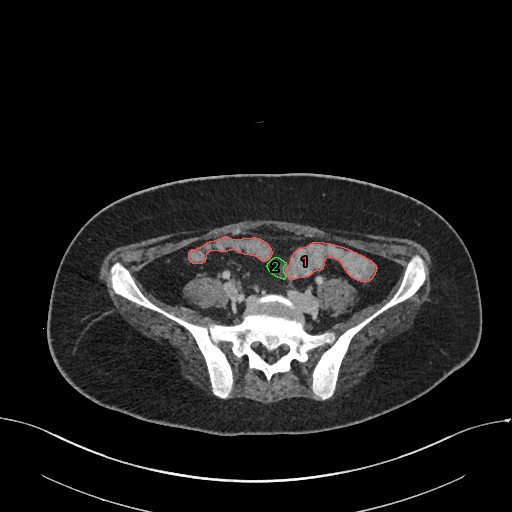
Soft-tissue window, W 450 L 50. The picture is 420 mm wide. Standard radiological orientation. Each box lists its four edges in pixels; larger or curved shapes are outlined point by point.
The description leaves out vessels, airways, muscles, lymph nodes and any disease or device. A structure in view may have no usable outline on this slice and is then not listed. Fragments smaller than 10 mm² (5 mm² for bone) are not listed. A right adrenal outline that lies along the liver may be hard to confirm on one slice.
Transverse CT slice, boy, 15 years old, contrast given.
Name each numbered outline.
1: large bowel
2: bladder
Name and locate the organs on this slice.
Large bowel: outline (224, 236) (232, 239) (252, 237) (259, 238) (269, 245) (272, 254) (269, 259) (266, 261) (262, 261) (254, 255) (244, 254) (235, 249) (230, 249) (227, 251) (211, 250) (206, 254) (204, 262) (190, 262) (188, 259) (188, 252) (191, 249) (194, 250) (209, 241) (216, 240); outline (312, 242) (334, 244) (364, 256) (376, 265) (375, 274) (369, 281) (357, 280) (346, 272) (337, 259) (327, 257) (322, 269) (316, 270) (308, 276) (289, 279) (286, 274) (286, 267) (289, 264) (291, 256) (297, 249) (305, 247). The bladder is at outline (274, 257) (278, 257) (286, 262) (286, 264) (283, 267) (283, 271) (285, 274) (284, 279) (272, 274) (266, 266) (267, 263). The bone is at outline (116, 264) (119, 264) (128, 272) (141, 294) (151, 304) (176, 318) (192, 325) (204, 327) (207, 330) (210, 341) (224, 355) (231, 370) (231, 386) (225, 397) (217, 395) (214, 392) (206, 360) (196, 339) (185, 326) (163, 313) (128, 299) (115, 291) (112, 283) (113, 274) (111, 270); outline (250, 315) (294, 320) (300, 323) (302, 329) (311, 336) (321, 336) (329, 332) (333, 333) (335, 338) (331, 343) (324, 341) (308, 349) (305, 352) (306, 360) (300, 361) (294, 358) (290, 361) (288, 370) (273, 373) (268, 379) (261, 369) (250, 367) (249, 358) (245, 353) (240, 356) (234, 353) (231, 341) (224, 339) (215, 341) (210, 332) (210, 328) (214, 326) (239, 325) with a hole (256, 340) (261, 341) (270, 349) (280, 343) (286, 343) (290, 347) (290, 351) (270, 366) (250, 348) (251, 342); outline (269, 295) (275, 295) (285, 298) (291, 303) (291, 306) (286, 305) (277, 300) (267, 302) (260, 301) (261, 298); outline (416, 257) (421, 260) (423, 266) (425, 275) (422, 283) (412, 295) (380, 312) (351, 337) (339, 365) (332, 393) (322, 398) (315, 392) (313, 386) (313, 373) (321, 357) (341, 335) (372, 316) (394, 297) (400, 288) (408, 264). Body surface (skin): outline (293, 172) (352, 178) (400, 192) (434, 210) (457, 233) (473, 263) (481, 302) (481, 334) (474, 353) (466, 363) (420, 397) (372, 419) (318, 433) (274, 435) (214, 435) (143, 421) (101, 407) (64, 378) (54, 362) (46, 334) (50, 297) (66, 250) (95, 214) (125, 196) (178, 180) (225, 174).